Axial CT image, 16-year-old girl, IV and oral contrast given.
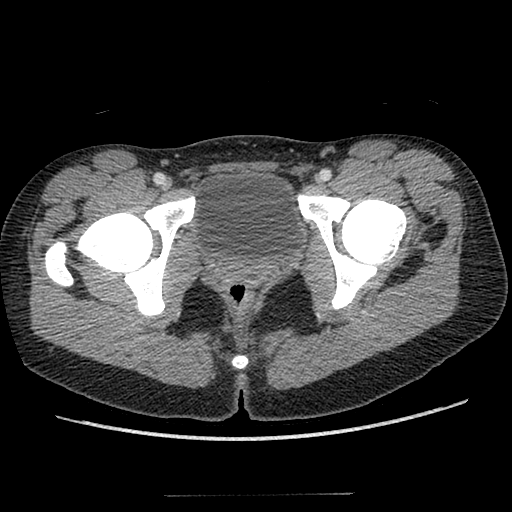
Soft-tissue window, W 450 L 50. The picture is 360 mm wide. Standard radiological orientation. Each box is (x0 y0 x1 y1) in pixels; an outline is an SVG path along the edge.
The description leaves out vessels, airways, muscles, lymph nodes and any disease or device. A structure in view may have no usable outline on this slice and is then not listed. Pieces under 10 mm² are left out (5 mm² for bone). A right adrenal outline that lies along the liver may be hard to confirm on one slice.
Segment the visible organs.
Right proximal femur: (45 242 73 285); outline M116 213H127L136 217L147 226L151 236V249L148 258L138 268L131 271L109 269L79 248L82 235L94 222Z
Urinary bladder: outline M240 173H270L290 184L307 236L300 260L242 262L205 258L198 253L195 241L198 185L212 175Z
Rectum: (221 275 257 318)
Uterus and cervix: (257 267 277 281)
Left proximal femur: outline M368 200H381L393 204L402 210L405 216V230L397 250L388 260L379 263H370L354 256L347 249L342 235L343 223L348 213L360 203Z
Other bones: outline M189 197L195 201L193 215L188 222L176 230L165 264L161 286L164 307L156 315H146L139 310L137 299L124 279L126 272L138 269L149 258L156 259L162 250L160 233L157 230L151 231L149 229L143 221L144 214L160 204Z; (232 356 247 367); outline M301 195L328 196L346 200L352 208L341 222L334 221L331 224L334 246L342 255L349 252L363 262L378 266L375 273L356 292L351 301L343 307L335 308L332 305L336 290L334 264L315 222L306 219L300 210L298 198Z
Outer skin contour: outline M239 134L279 136L308 142H327L367 134H402L432 140L452 151L466 164L481 188L509 277V293L496 322L483 335L425 375L381 399L342 413L296 421L267 423L257 421L243 411L215 422L149 417L98 403L33 372L24 362L12 332L1 295L0 271L1 224L27 182L53 160L81 148L103 144H127L145 149L175 148Z